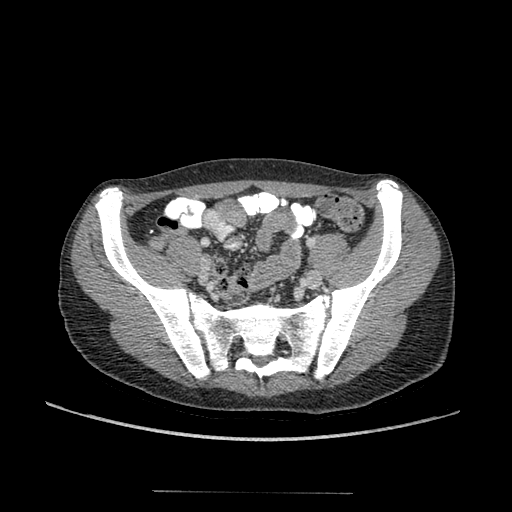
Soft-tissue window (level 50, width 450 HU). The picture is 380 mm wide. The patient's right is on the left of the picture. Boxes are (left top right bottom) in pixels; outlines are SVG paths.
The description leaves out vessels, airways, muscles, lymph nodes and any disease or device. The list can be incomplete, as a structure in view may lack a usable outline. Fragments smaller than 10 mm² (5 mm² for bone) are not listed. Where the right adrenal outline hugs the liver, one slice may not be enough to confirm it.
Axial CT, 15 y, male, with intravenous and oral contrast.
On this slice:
[{"structure": "small intestine", "location": ["outline M259 191L297 202L303 207L309 205L315 210L316 219L304 227L300 237L301 265L290 276L250 294L222 297L215 287L216 277L212 273L214 254L225 260L233 274L243 262L254 264L278 253L280 244L288 235L277 231L271 249L260 253L254 245V236L264 215H251L247 218L248 227L237 231L243 240L241 247L231 251L201 228L192 229L183 236H171L159 231L155 221L166 204L177 197L193 198L209 206L221 198Z"]},
{"structure": "large intestine", "location": ["(148 235 168 250)", "(315 194 365 233)"]},
{"structure": "skeleton", "location": ["outline M382 180L394 182L402 194L400 252L389 272L370 291L332 370L320 378L315 372L323 330L304 371L281 370L260 377L255 371L236 369V362L247 358L256 367H263L279 357L290 358L292 348L285 333H278L271 352L265 355L250 353L244 338L233 336L224 355L227 368L219 370L211 363L205 334L194 326L209 370L206 375L196 377L172 345L147 298L124 279L107 258L95 206L105 189L117 188L121 192L119 215L124 250L139 276L150 285L162 289L183 288L187 295L191 293L221 312L259 304L293 309L325 295L329 297L323 322L325 328L332 316V292L362 282L377 261L383 239V213L376 186Z with a hole M190 309L194 315L193 326L188 317Z"]},
{"structure": "outer skin contour", "location": ["outline M228 158H275L354 174H387L403 181L424 200L447 237L455 273L451 340L442 364L433 374L388 397L345 411L317 414L211 411L177 405L148 395L104 375L82 356L66 330L60 311L58 286L62 245L86 198L109 180L145 178L191 164Z"]}]